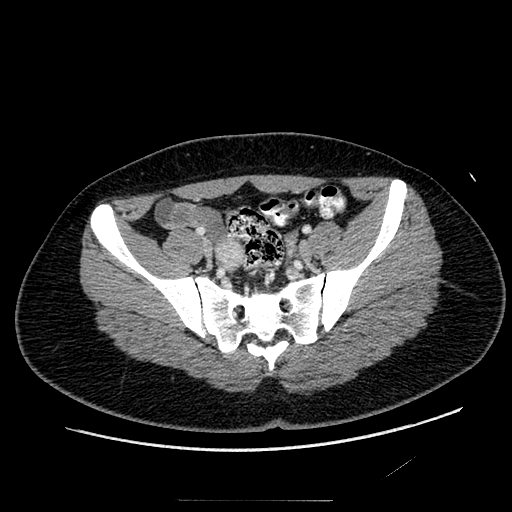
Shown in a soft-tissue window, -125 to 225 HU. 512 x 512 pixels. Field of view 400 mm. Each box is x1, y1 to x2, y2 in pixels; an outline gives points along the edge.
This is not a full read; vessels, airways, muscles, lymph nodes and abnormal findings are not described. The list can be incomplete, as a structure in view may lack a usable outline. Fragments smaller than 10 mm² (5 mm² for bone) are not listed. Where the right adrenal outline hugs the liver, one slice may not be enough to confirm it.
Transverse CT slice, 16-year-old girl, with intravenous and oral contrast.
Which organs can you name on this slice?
Large intestine, uterus and cervix and gonad (ovary).
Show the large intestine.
Outline [328, 184, 339, 187, 346, 198, 345, 209, 334, 217, 324, 218, 316, 205, 300, 207, 284, 226, 276, 228, 284, 241, 284, 255, 280, 264, 246, 270, 243, 266, 246, 258, 244, 245, 228, 234, 226, 213, 246, 204, 256, 208, 272, 196, 295, 200, 302, 198, 309, 190, 316, 191].
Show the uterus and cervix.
At x1=214 y1=239 x2=243 y2=271.
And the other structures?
Gonad (ovary): outline [163, 199, 171, 199, 176, 202, 191, 203, 214, 209, 221, 217, 225, 228, 225, 236, 220, 240, 210, 239, 202, 224, 197, 220, 181, 227, 169, 229, 163, 227, 158, 222, 154, 214, 156, 205]
Bones: outline [394, 180, 402, 181, 406, 187, 394, 236, 360, 274, 346, 308, 327, 331, 321, 320, 321, 305, 317, 315, 316, 339, 309, 343, 298, 343, 285, 327, 279, 327, 268, 340, 254, 332, 247, 333, 234, 349, 223, 352, 217, 337, 207, 330, 202, 317, 203, 337, 183, 322, 167, 298, 147, 278, 113, 255, 91, 226, 94, 210, 102, 204, 108, 205, 128, 251, 148, 273, 159, 279, 190, 277, 194, 281, 198, 277, 206, 277, 241, 298, 278, 295, 292, 282, 358, 266, 376, 242] with a hole [325, 275, 326, 284, 321, 296, 319, 291] with a hole [282, 297, 292, 305, 288, 312, 279, 308] with a hole [237, 304, 245, 310, 242, 320, 250, 317, 244, 324, 233, 318, 235, 313, 232, 309]; outline [283, 341, 286, 341, 288, 344, 286, 348, 276, 357, 273, 362, 273, 367, 271, 369, 268, 361, 262, 355, 255, 356, 248, 350, 249, 344, 253, 344, 265, 349, 267, 347, 273, 347]
Skin surface: outline [261, 132, 300, 132, 359, 144, 416, 168, 439, 183, 481, 228, 495, 252, 503, 275, 503, 317, 485, 354, 457, 379, 404, 407, 362, 421, 310, 431, 270, 429, 260, 433, 210, 435, 159, 429, 99, 413, 47, 385, 22, 355, 14, 316, 26, 271, 66, 206, 97, 179, 168, 146, 210, 136]